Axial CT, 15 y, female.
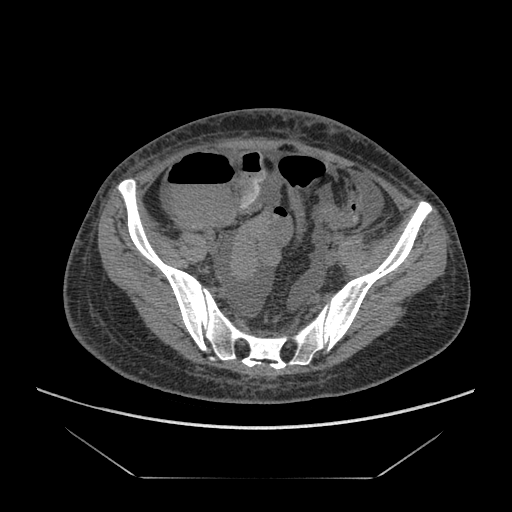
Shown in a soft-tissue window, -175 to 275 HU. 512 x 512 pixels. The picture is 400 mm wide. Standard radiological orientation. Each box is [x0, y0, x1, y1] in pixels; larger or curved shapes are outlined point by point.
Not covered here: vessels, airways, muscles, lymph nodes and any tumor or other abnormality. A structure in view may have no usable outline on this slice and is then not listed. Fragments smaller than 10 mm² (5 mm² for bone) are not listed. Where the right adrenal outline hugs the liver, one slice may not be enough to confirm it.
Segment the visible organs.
Large intestine: outline 199,149 230,150 232,153 235,179 231,187 236,197 237,212 235,220 229,225 190,229 179,221 174,212 164,175 178,157; outline 284,154 308,155 318,158 326,164 322,177 315,184 299,190 305,212 305,231 300,241 296,235 294,213 288,199 286,187 279,177 276,167 279,157; [318, 190, 361, 229]
Small intestine: outline 251,149 261,149 272,158 279,183 280,203 291,216 293,233 287,244 281,247 282,259 276,266 259,267 249,279 241,281 230,268 232,242 240,225 262,210 258,207 242,213 235,186 239,153
Skeleton: outline 125,180 132,180 135,184 139,219 156,255 166,265 193,277 210,294 221,314 243,334 255,338 283,338 285,340 279,349 283,367 273,367 275,361 267,357 255,358 256,363 253,365 245,364 243,360 250,355 251,347 243,337 233,343 234,357 231,359 223,359 217,354 204,328 202,333 205,348 202,349 197,344 183,321 167,277 136,247 130,237 126,203 119,189; outline 422,202 427,203 431,209 421,222 404,260 369,287 350,325 331,347 328,347 326,342 306,363 292,363 298,348 296,340 298,334 318,317 346,284 374,271 384,262
Outer skin contour: outline 252,108 299,110 340,122 386,150 442,202 455,227 469,277 469,306 465,320 455,338 443,350 389,381 364,391 297,403 242,405 190,399 140,385 107,367 78,341 64,308 64,276 78,231 104,181 131,154 175,128 215,114